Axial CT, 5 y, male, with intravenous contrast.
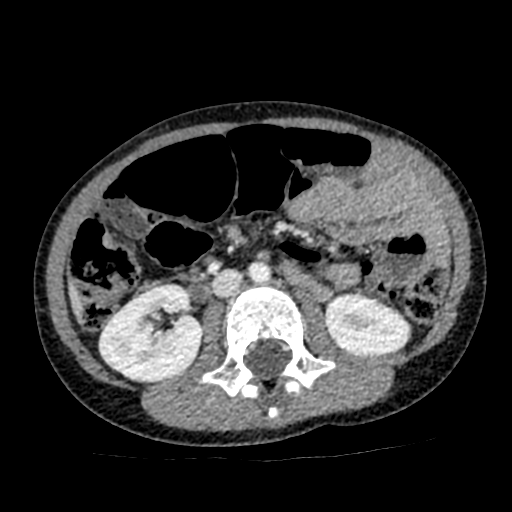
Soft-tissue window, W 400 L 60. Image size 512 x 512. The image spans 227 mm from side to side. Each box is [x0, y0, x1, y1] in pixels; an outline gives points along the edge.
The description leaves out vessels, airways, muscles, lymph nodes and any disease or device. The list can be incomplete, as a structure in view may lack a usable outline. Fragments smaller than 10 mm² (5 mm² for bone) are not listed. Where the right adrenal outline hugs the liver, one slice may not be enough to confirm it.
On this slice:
The liver is at [67, 278, 80, 321]. Duodenum at [187, 282, 211, 304]. Small bowel: outline 115,177 126,197 135,206 163,215 155,221 137,241 132,241 121,235 101,213 91,208 97,195; [277, 258, 361, 302]; outline 288,125 358,132 405,159 427,183 441,207 451,239 451,265 429,261 405,284 393,287 379,279 374,295 360,291 375,266 370,248 365,244 329,237 284,215 286,191 297,166 284,148. The large bowel is at outline 90,212 100,215 117,237 135,248 135,256 141,266 138,289 93,333 84,322 80,297 68,272 70,242 81,220; outline 248,122 273,122 284,129 283,152 295,167 277,211 198,223 142,207 124,191 119,180 120,170 138,156 166,144; outline 164,218 194,224 213,234 217,238 215,247 204,259 191,267 178,270 158,267 145,257 141,244 149,230; [278, 239, 323, 263]; [360, 260, 373, 275]; outline 428,264 436,264 448,269 450,282 439,315 433,323 425,325 395,307 387,298 377,294 376,289 380,281 392,289 406,286. Right kidney at outline 164,283 180,286 189,297 187,313 197,320 202,330 197,353 187,370 167,379 143,382 127,378 101,356 98,348 100,334 110,318 127,303. Left kidney at outline 349,292 369,296 395,309 409,324 410,335 407,343 401,349 380,357 357,355 340,348 326,327 325,308 329,300. Bone at outline 259,287 276,290 289,298 299,313 303,346 312,356 330,361 333,366 310,385 290,391 287,384 292,378 284,372 292,359 290,347 283,339 260,336 248,344 242,358 251,374 249,382 256,388 256,394 252,397 240,392 231,395 220,385 204,381 203,377 226,360 227,318 233,302 243,292; [270, 409, 276, 416]. Body surface (skin) at outline 255,101 324,106 390,126 424,144 450,167 473,203 483,239 485,294 477,325 449,374 418,401 386,417 356,425 324,427 272,443 239,447 187,447 142,437 106,421 84,406 62,382 46,355 34,307 34,268 42,235 68,190 101,159 137,134 191,110.